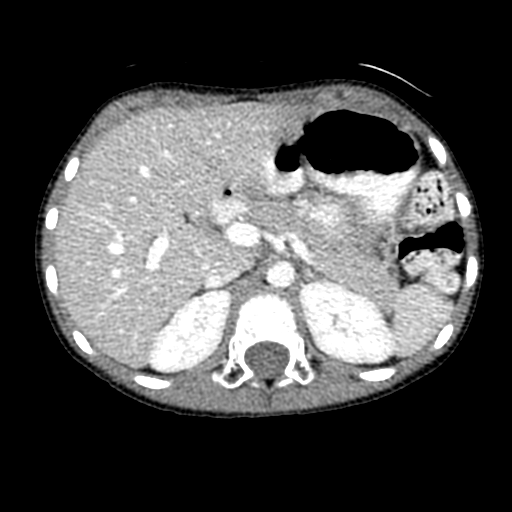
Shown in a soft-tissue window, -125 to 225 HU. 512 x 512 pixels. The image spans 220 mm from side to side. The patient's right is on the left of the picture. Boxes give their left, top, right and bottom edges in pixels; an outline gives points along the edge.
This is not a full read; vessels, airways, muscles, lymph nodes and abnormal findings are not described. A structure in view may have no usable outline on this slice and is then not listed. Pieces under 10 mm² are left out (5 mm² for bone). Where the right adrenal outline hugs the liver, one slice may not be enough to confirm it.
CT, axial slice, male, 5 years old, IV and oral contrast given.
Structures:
[{"structure": "liver", "location": ["outline (244, 102) (319, 106) (223, 180) (206, 198) (205, 218) (209, 230) (222, 240) (250, 248) (254, 253) (254, 263) (227, 283) (199, 289) (187, 297) (169, 315) (151, 341) (143, 366) (122, 363) (86, 338) (62, 297) (56, 235) (70, 188) (96, 144) (130, 118)"], "area": "68.2 cm²"},
{"structure": "right kidney", "location": ["outline (212, 290) (224, 290) (230, 295) (225, 329) (215, 351) (200, 363) (181, 371) (168, 373) (154, 369) (149, 363) (150, 352) (168, 322) (186, 302)"], "area": "8.1 cm²"},
{"structure": "duodenum", "location": ["left=210, top=181, right=249, bottom=224"], "area": "2.2 cm²"},
{"structure": "spinal canal", "location": ["left=246, top=343, right=287, bottom=375"]},
{"structure": "pancreas", "location": ["outline (260, 206) (280, 206) (304, 220) (316, 221) (343, 240) (362, 258) (386, 269) (398, 283) (391, 311) (387, 313) (370, 295) (324, 274) (318, 266) (312, 246) (297, 233) (252, 223) (250, 212)"], "area": "8.8 cm²"},
{"structure": "stomach", "location": ["outline (333, 106) (358, 108) (385, 116) (404, 127) (417, 143) (420, 153) (417, 175) (399, 214) (385, 229) (367, 227) (346, 200) (319, 187) (304, 187) (289, 195) (274, 196) (258, 184) (260, 169) (270, 151) (309, 117)"], "area": "23.6 cm²"},
{"structure": "small intestine", "location": ["outline (304, 190) (314, 190) (321, 195) (334, 197) (343, 202) (355, 218) (355, 227) (353, 232) (349, 236) (345, 237) (329, 229) (314, 218) (302, 216) (296, 210) (295, 200) (298, 194)"], "area": "3.2 cm²"},
{"structure": "left kidney", "location": ["outline (317, 279) (329, 280) (365, 296) (377, 307) (392, 338) (393, 350) (387, 359) (377, 363) (351, 363) (333, 357) (315, 345) (298, 293)"], "area": "10.5 cm²"},
{"structure": "spleen", "location": ["outline (415, 283) (425, 284) (450, 298) (453, 302) (452, 313) (442, 327) (421, 348) (409, 356) (399, 357) (395, 353) (394, 345) (394, 311) (401, 290)"], "area": "5.9 cm²"},
{"structure": "large intestine", "location": ["outline (428, 168) (435, 168) (444, 176) (463, 233) (465, 251) (458, 292) (446, 291) (410, 277) (398, 267) (395, 260) (400, 221) (418, 175)"], "area": "11.6 cm²"},
{"structure": "bones", "location": ["left=46, top=208, right=57, bottom=229", "left=46, top=266, right=57, bottom=293", "left=65, top=158, right=78, bottom=180", "left=73, top=331, right=92, bottom=353", "left=135, top=376, right=169, bottom=388", "outline (268, 294) (276, 296) (281, 301) (284, 300) (289, 307) (293, 315) (294, 331) (303, 341) (303, 354) (307, 364) (314, 371) (313, 377) (307, 383) (301, 383) (293, 378) (290, 382) (279, 385) (288, 378) (285, 369) (290, 360) (290, 351) (282, 343) (265, 339) (250, 345) (244, 352) (244, 362) (252, 375) (236, 386) (226, 387) (212, 377) (214, 374) (220, 376) (224, 372) (230, 358) (230, 340) (236, 332) (239, 312) (251, 298) (264, 297)", "left=360, top=368, right=394, bottom=381", "left=429, top=138, right=445, bottom=163", "left=434, top=324, right=452, bottom=348", "left=456, top=193, right=470, bottom=216", "left=466, top=257, right=477, bottom=285"]},
{"structure": "skin surface", "location": ["outline (329, 77) (368, 80) (403, 98) (442, 136) (469, 183) (480, 221) (483, 274) (470, 323) (448, 358) (424, 377) (373, 401) (311, 414) (252, 418) (196, 417) (157, 409) (124, 395) (75, 360) (58, 339) (46, 314) (36, 278) (34, 244) (38, 212) (49, 180) (94, 111) (124, 90) (161, 80) (255, 87)"]}]